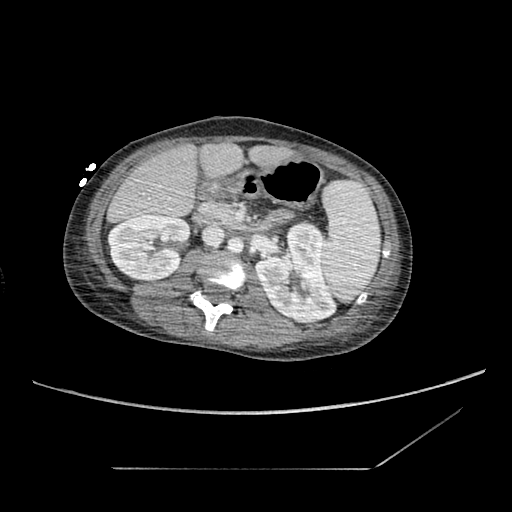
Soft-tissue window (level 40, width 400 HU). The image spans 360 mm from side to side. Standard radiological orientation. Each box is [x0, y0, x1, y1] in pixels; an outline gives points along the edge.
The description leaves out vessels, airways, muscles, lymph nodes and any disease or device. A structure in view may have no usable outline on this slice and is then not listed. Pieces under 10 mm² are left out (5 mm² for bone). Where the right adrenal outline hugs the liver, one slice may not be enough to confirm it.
CT, axial slice, 15 y, girl, IV contrast given.
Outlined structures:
[{"structure": "spinal canal", "location": ["[204, 285, 228, 302]"]},
{"structure": "liver", "location": ["outline 224,142 239,146 243,165 227,175 211,179 199,169 193,206 186,214 150,211 114,223 106,219 110,203 124,180 150,158 182,143 199,147", "[248, 145, 296, 166]"], "area": "33.9 cm²"},
{"structure": "spleen", "location": ["outline 337,179 355,180 366,189 377,216 380,235 375,272 363,290 346,304 334,297 322,271 322,251 328,235 328,218 322,204 322,192 329,182"], "area": "28.9 cm²"},
{"structure": "stomach", "location": ["outline 292,159 311,161 319,167 322,173 322,180 315,197 306,207 291,207 264,195 254,197 237,195 219,199 212,193 212,185 219,180 233,177 244,170 261,170"], "area": "17.5 cm²"},
{"structure": "pancreas", "location": ["[198, 202, 237, 226]"], "area": "3.4 cm²"},
{"structure": "duodenum", "location": ["[191, 212, 212, 226]", "[198, 184, 212, 200]", "[228, 225, 256, 232]"], "area": "3.0 cm²"},
{"structure": "small intestine", "location": ["[261, 208, 295, 228]"], "area": "2.3 cm²"},
{"structure": "right kidney", "location": ["outline 148,214 174,216 184,220 189,226 189,236 186,240 168,240 163,246 173,249 178,254 177,267 169,275 150,281 135,279 122,272 112,260 108,243 108,235 115,226 130,218"], "area": "20.4 cm²"},
{"structure": "left kidney", "location": ["outline 299,223 314,226 321,235 321,273 336,305 331,315 305,322 288,317 277,310 268,299 256,273 256,264 260,260 272,257 284,261 290,259 288,230"], "area": "24.2 cm²"},
{"structure": "bones", "location": ["outline 196,292 199,292 203,298 214,307 221,303 226,303 230,305 232,308 232,310 229,313 222,313 219,316 212,330 206,329 206,316 203,310 195,305 193,302 191,295", "outline 233,263 239,264 244,274 243,280 240,285 235,288 231,288 221,283 212,281 210,279 217,278 222,274 227,274 230,272 232,270 231,267", "[358, 293, 365, 302]", "[383, 251, 388, 256]"]},
{"structure": "skin surface", "location": ["outline 217,116 258,118 328,140 369,163 392,187 409,225 411,274 397,313 374,338 337,355 304,361 266,361 133,333 99,317 77,298 64,269 64,236 74,202 81,187 96,174 95,168 134,140 180,124"]}]